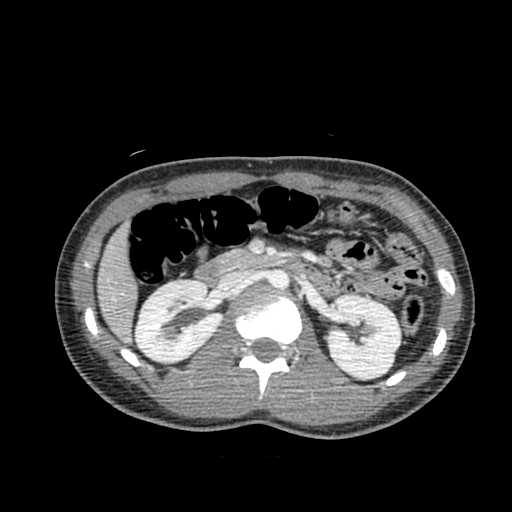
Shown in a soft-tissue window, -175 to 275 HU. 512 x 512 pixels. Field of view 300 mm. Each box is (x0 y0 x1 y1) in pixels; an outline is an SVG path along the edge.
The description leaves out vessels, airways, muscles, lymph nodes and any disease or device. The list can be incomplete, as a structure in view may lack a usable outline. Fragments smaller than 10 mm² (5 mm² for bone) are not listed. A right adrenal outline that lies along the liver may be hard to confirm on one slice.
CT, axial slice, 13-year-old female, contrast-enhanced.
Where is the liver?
Outline M126 220L128 221L127 256L137 287L131 321L132 342L130 344L121 341L109 327L97 294L98 273L105 247L112 235Z; 11.3 cm².
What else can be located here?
- Spinal canal: outline M261 337L272 339L279 347L278 355L273 360L266 363L259 360L252 351L253 342Z
- Spleen: (418 334 425 343)
- Pancreas: outline M238 247L243 248L252 254L262 256H279L282 258L246 269L232 271L220 277L218 265L215 262L209 260L227 250Z; 3.6 cm²
- Duodenum: outline M205 262H212L216 264L218 268V279L215 286L213 287L207 285L204 281L198 280L194 277V271L196 268Z; (278 258 301 271); 2.3 cm²
- Small intestine: (196 243 209 263); outline M331 237L339 240L357 239L374 245L381 258V263L377 267L381 271L401 265L420 266L427 275L428 284L422 287L406 282L403 294L395 299H380L349 292L335 297L323 295L305 273L299 272L304 262L319 272L336 278L368 274L371 271L331 259L324 251V244Z; 15.1 cm²
- Large intestine: outline M271 185L311 193L318 198L321 208L347 199L355 206L356 222L352 226L322 224L302 230L291 229L281 235H268L257 230L247 241L232 247L204 241L183 262L171 267L162 281L144 290L140 288L128 254L130 222L137 212L157 203L212 194L250 197Z; outline M393 231L403 233L415 244L423 256V262L421 264H402L398 263L393 259L389 254L384 242L386 235Z; outline M411 292H417L422 297L424 309L421 323L417 333L413 336H407L402 328L401 314L406 296Z; 44.3 cm²
- Right kidney: outline M179 279L203 282L207 293L202 299L184 297L172 302L159 323L158 331L162 338L169 342L173 341L189 326L195 325L213 312H219L223 317L213 333L187 357L176 363L161 364L147 357L140 350L135 341V328L139 311L147 298L164 284Z; 13.4 cm²
- Left kidney: outline M342 295L361 296L383 304L392 312L399 325L401 338L395 360L391 368L380 377L371 380L356 379L344 372L330 355L328 330L334 325L341 327L349 339L358 346L362 344L360 336L377 332L364 321L359 325H350L331 319V313L337 308L334 300Z; 15.6 cm²
- Bones: (85 308 98 335); (121 349 140 366); outline M267 294L284 296L291 300L297 308L301 320V331L290 343L283 344L266 336L253 340L246 339L236 327V319L246 303L255 296Z; outline M250 354L263 363H269L277 357H282L285 359V362L289 370L286 372H272L268 378L263 393H261L259 389V376L257 372L251 368H241L239 366V363L243 357Z; (386 371 405 385); (433 328 446 355); (438 269 455 294)
- Skin surface: outline M208 156H327L362 160L400 174L429 198L450 222L463 245L473 279L475 322L460 367L435 397L388 427L331 438L299 435L287 428L259 424L233 428L165 427L119 411L87 385L66 354L54 307L56 267L70 229L88 204L124 175L161 162Z